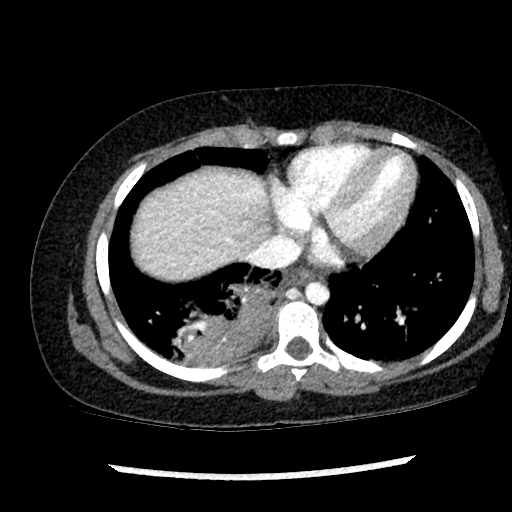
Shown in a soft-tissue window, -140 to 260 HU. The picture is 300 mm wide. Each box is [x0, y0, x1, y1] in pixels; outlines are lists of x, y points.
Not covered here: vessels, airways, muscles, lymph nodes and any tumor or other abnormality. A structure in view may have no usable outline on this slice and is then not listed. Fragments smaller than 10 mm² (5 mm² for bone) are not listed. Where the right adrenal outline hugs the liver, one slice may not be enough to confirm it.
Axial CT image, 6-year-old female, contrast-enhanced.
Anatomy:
- Spinal canal: outline 296,336 303,337 312,348 312,351 307,357 301,360 293,358 285,351 288,342
- Right lung: outline 198,148 258,150 267,161 258,170 246,165 204,163 195,153 196,167 154,185 137,200 127,224 127,258 140,276 163,286 183,286 207,280 235,264 245,265 246,270 237,277 237,281 226,277 219,283 217,291 221,295 213,296 214,301 222,306 217,313 206,311 192,298 178,295 179,324 171,334 166,327 163,329 163,342 151,343 148,336 142,338 136,333 120,307 110,277 110,241 118,211 140,180 167,160
- Left lung: outline 422,157 449,181 465,211 473,245 473,276 469,294 447,330 427,346 422,345 417,352 404,351 395,356 376,357 360,349 347,351 334,342 324,326 324,311 332,297 330,278 341,274 348,277 360,274 406,227 422,182 with a hole 436,265 447,271 442,282 430,285 428,282 435,274 with a hole 396,302 401,305 417,302 422,308 408,316 410,327 405,347 402,343 403,330 391,321 with a hole 359,303 362,305 362,317 370,322 364,332 352,322 with a hole 342,311 350,317 347,324 341,320
- Heart: outline 342,141 398,148 415,162 417,178 407,214 394,236 363,263 347,270 332,271 312,263 293,236 276,229 268,174 286,164 302,148
- Esophagus: outline 297,266 307,268 310,272 310,275 308,279 299,285 289,285 285,281 285,273 287,270
- Liver: outline 209,166 240,169 266,183 273,208 271,232 247,253 189,279 167,280 144,271 134,257 131,244 132,225 141,202 159,188
- Bones: outline 102,234 105,235 107,240 107,265 109,279 109,287 107,293 104,292 102,289 98,279 96,268 96,248 98,240; outline 142,164 144,164 145,166 141,175 121,202 116,206 114,201 119,187 128,175; outline 117,322 120,323 143,346 166,361 188,368 221,368 226,371 215,378 202,381 192,381 176,377 159,370 142,358 131,347 119,330 116,323; outline 292,302 303,302 315,312 318,324 317,342 325,352 332,356 336,355 327,344 327,339 340,350 361,360 370,361 381,369 373,372 358,371 346,368 340,363 338,369 334,371 321,363 314,362 308,365 278,364 266,371 261,370 257,365 258,360 271,354 280,340 279,312 286,304 with a hole 297,335 305,338 313,349 302,361 295,360 284,351 286,344; [278, 133, 296, 143]; [291, 368, 306, 380]; [391, 133, 415, 147]; outline 472,298 474,298 475,300 474,308 469,321 462,332 439,355 425,363 422,363 425,357 433,349 434,346 453,326 468,302; outline 457,180 459,180 464,185 474,202 476,213 478,215 477,234 475,234 472,229 468,214 460,197 456,184
- Skin surface: outline 310,84 369,84 412,92 464,118 483,140 510,214 510,299 489,358 473,387 446,401 362,419 315,425 215,429 141,423 93,409 72,398 54,380 44,363 30,310 30,271 36,239 48,207 69,172 108,131 131,115 159,102 213,90